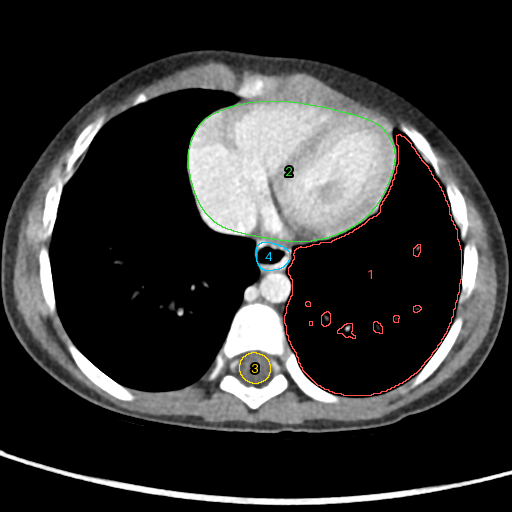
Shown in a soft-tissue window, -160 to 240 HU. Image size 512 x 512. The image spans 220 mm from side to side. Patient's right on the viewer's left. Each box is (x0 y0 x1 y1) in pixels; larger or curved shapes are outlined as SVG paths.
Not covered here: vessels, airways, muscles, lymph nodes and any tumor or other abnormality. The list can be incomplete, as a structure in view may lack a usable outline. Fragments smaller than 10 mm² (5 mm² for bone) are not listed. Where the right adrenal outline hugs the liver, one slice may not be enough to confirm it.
Pediatric CT, axial slice, 6-year-old girl, contrast given.
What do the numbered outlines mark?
1: left lung
2: heart
3: spinal canal
4: esophagus
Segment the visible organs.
Spinal canal: (239 352 270 383). Right lung at outline M191 90L223 92L231 99L203 116L189 136L185 151L189 195L200 221L209 230L253 243L252 258L257 276L243 289L219 348L207 368L194 381L175 389H138L105 373L68 334L56 303L50 258L52 238L64 190L102 130L116 118L154 100Z with a hole M142 284L146 287L130 302L131 292Z with a hole M172 296L194 313L170 318L159 312L157 306Z. Left lung at outline M398 134L411 143L428 166L449 206L461 249L459 292L446 333L416 373L380 393H334L317 385L302 370L288 340L284 323L286 306L292 294L288 267L296 248L330 242L351 232L380 211L396 172Z with a hole M347 323L352 324L354 338L337 332Z. Heart at outline M257 101H290L322 106L366 118L384 129L394 147L393 170L381 199L365 218L326 238L288 241L227 229L204 212L194 193L188 169L192 136L198 125L211 114L237 104Z. The esophagus is at (255 242 289 270). Bones: (40 253 54 309); (43 181 61 228); outline M89 126L92 127L91 129L93 131L94 130L95 133L87 146L76 158L68 170V160L73 153L74 146L83 131Z; outline M71 347H73L102 373L122 387L131 396V399H120L95 384L76 363L70 349Z; outline M280 374L286 380L285 388L255 408L250 407L243 400L233 393L222 389L220 386V384L226 376H232L245 387L261 389L267 386L277 375Z; (224 304 282 357); (241 81 262 94); outline M292 354L302 374L315 386L333 396L336 399L335 401H322L316 399L307 394L299 386L286 366V362L290 355Z; outline M404 128L411 132H416L425 140L436 159L437 170L431 161L404 130Z; outline M457 320H460L461 322L460 329L448 352L429 375L418 383H416L415 382L418 376L440 347L452 326Z; (448 187 468 234); (462 246 477 293). Skin surface at outline M201 49L306 58L363 74L418 107L447 135L469 163L487 193L510 245V304L485 360L470 380L449 398L399 421L360 430L242 433L195 429L147 421L96 405L57 381L22 346L1 313L0 250L1 224L26 175L62 125L108 84L150 61Z.